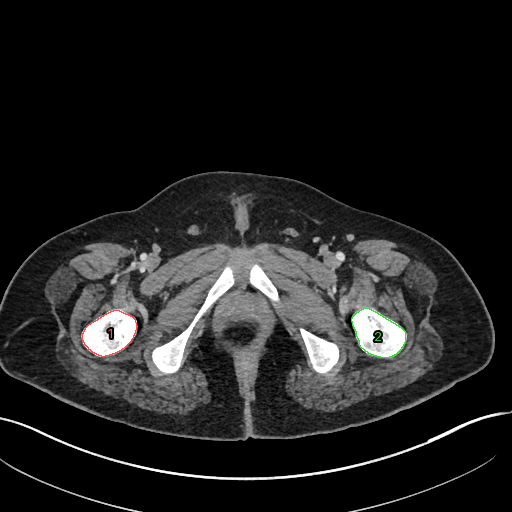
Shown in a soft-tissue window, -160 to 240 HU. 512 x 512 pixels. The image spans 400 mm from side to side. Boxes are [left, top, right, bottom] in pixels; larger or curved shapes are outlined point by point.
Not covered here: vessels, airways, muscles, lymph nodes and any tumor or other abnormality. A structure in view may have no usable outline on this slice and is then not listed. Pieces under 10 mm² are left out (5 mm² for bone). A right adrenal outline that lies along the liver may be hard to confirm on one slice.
Axial CT image, male aged 16, with contrast.
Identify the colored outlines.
1: right proximal femur
2: left proximal femur
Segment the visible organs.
Right proximal femur: [82, 310, 136, 356]. Left proximal femur: [351, 308, 405, 357]. Other bones at outline 226,268 231,270 233,283 202,313 194,324 186,340 178,368 172,372 164,372 160,370 152,359 153,351 156,348 170,342 189,327 204,304 209,291; outline 256,265 262,270 276,289 277,299 272,299 250,281 250,272 252,268; outline 300,329 303,329 327,342 330,342 337,347 339,354 338,359 326,372 322,373 314,368 301,335. Outer skin contour: outline 206,172 246,172 296,180 353,208 394,220 436,240 467,273 489,313 495,342 487,363 446,391 374,423 296,439 238,441 172,437 101,419 1,370 1,295 22,263 39,246 95,218 133,210 171,184.